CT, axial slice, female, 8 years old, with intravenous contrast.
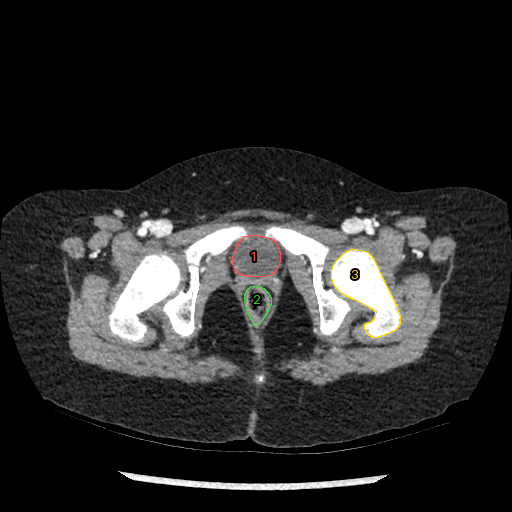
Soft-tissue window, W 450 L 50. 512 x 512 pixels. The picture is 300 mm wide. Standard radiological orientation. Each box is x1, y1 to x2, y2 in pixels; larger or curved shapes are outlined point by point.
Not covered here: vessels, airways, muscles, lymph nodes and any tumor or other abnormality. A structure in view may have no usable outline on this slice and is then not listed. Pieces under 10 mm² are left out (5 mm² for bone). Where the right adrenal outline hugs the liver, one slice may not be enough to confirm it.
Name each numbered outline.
1: bladder
2: rectum
3: upper left femur
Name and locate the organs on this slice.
Bladder at x1=232 y1=235 x2=280 y2=276. Rectum at x1=244 y1=286 x2=271 y2=325. Upper right femur: outline [153, 254, 169, 256, 179, 268, 177, 287, 173, 292, 136, 315, 146, 327, 142, 339, 136, 341, 122, 339, 110, 330, 110, 314, 141, 260]. Upper left femur at outline [351, 249, 366, 251, 374, 259, 400, 315, 400, 324, 394, 331, 378, 337, 368, 335, 364, 324, 374, 318, 375, 312, 368, 306, 344, 295, 334, 286, 331, 279, 332, 266, 343, 253]. The remaining bones are at outline [234, 226, 243, 228, 246, 235, 236, 238, 220, 253, 214, 255, 208, 251, 199, 259, 197, 267, 200, 286, 194, 307, 194, 330, 188, 336, 182, 336, 174, 330, 163, 307, 180, 291, 186, 293, 189, 289, 191, 274, 188, 269, 190, 264, 186, 259, 186, 251, 195, 242, 208, 234, 219, 229]; outline [272, 227, 294, 230, 310, 237, 327, 248, 327, 253, 321, 265, 322, 287, 326, 291, 331, 290, 344, 300, 350, 308, 338, 328, 330, 334, 324, 334, 320, 330, 319, 307, 313, 288, 314, 276, 309, 257, 304, 253, 293, 254, 277, 239, 272, 236, 266, 236, 266, 231]. The body surface (skin) is at outline [251, 146, 311, 154, 390, 190, 406, 192, 460, 186, 483, 190, 504, 204, 510, 214, 510, 297, 485, 367, 463, 399, 432, 419, 410, 427, 348, 443, 284, 449, 248, 441, 203, 444, 153, 437, 79, 415, 42, 394, 19, 351, 1, 298, 0, 240, 1, 220, 5, 215, 26, 198, 40, 192, 65, 188, 121, 190, 184, 160, 219, 150].